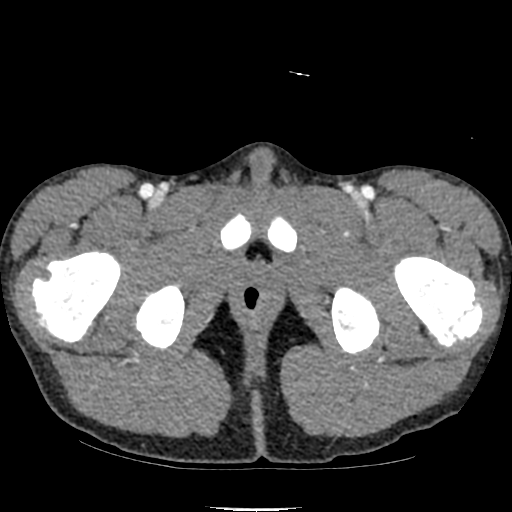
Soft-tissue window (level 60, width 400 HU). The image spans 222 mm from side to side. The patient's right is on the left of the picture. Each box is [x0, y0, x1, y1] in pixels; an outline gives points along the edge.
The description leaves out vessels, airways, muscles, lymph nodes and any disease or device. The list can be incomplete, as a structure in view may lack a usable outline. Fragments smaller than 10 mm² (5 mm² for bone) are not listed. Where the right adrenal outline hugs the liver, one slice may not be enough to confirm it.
Transverse CT slice, 5 y, male, IV contrast given.
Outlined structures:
Right proximal femur: outline 89,251 112,254 121,265 121,274 113,293 86,335 76,342 64,341 38,324 31,308 32,286 36,279 47,279 51,275 47,267 49,262. The rectum is at [241, 283, 262, 316]. The prostate is at [245, 265, 270, 283]. The left proximal femur is at outline 407,255 433,258 473,283 483,314 481,327 474,335 457,345 448,345 429,331 403,298 394,278 394,262. The other bones are at [136, 285, 184, 348]; [220, 214, 251, 249]; [267, 217, 297, 251]; [331, 288, 379, 353]. The outer skin contour is at outline 255,143 277,146 303,163 331,173 354,173 399,165 439,170 465,181 487,198 510,227 511,272 507,299 510,304 489,358 471,392 451,415 430,427 367,454 315,464 170,462 122,451 76,429 62,419 45,399 1,304 4,300 0,272 1,228 35,187 63,171 105,163 160,173 180,173 203,167.